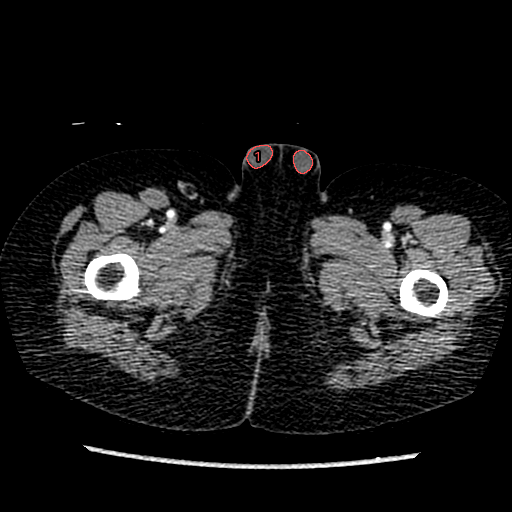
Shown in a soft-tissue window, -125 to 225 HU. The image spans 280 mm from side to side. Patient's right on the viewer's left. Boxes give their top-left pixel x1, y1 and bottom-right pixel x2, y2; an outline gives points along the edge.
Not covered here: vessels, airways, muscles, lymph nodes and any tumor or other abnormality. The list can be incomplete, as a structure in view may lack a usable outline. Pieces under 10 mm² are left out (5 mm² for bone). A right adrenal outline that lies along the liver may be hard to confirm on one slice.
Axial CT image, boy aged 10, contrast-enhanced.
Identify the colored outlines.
1: gonads (testes)
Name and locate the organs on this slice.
Gonads (testes): outline [259, 145, 270, 146, 272, 150, 272, 155, 265, 164, 260, 167, 254, 168, 248, 163, 246, 156, 250, 149]; outline [298, 150, 304, 150, 310, 155, 312, 159, 312, 165, 310, 169, 304, 173, 298, 172, 293, 163, 293, 155]
Bones: outline [117, 253, 127, 254, 138, 268, 137, 294, 127, 299, 99, 299, 87, 291, 84, 274, 90, 262, 95, 258]; outline [415, 269, 424, 269, 433, 272, 445, 283, 448, 299, 444, 308, 432, 316, 426, 316, 410, 311, 401, 305, 401, 282]
Skin surface: outline [267, 143, 292, 144, 309, 150, 327, 176, 366, 164, 426, 166, 470, 178, 503, 201, 510, 213, 510, 299, 489, 359, 470, 393, 450, 407, 410, 421, 351, 435, 293, 438, 249, 426, 212, 434, 156, 431, 94, 411, 38, 382, 27, 369, 16, 344, 1, 299, 0, 271, 1, 241, 36, 194, 71, 167, 115, 151, 139, 148, 194, 150, 235, 167, 252, 148]